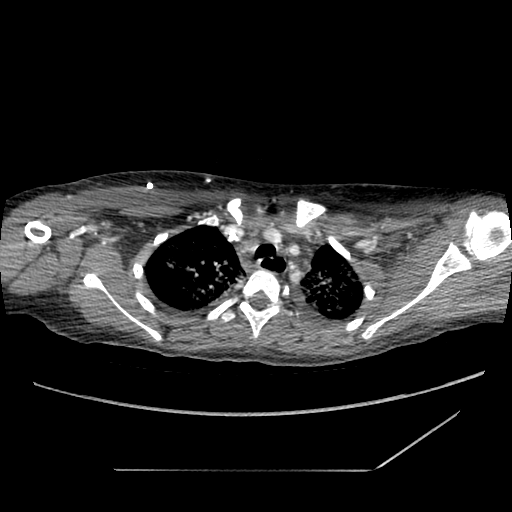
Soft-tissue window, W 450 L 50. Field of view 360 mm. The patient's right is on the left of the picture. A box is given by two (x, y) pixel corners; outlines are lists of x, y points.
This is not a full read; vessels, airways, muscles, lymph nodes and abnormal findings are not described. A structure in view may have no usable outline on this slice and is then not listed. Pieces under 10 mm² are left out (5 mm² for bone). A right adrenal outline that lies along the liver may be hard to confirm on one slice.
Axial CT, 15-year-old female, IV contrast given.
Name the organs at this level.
Right lung, spinal canal, esophagus and left lung.
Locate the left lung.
Outline (325, 245) (330, 246) (346, 261) (362, 288) (362, 297) (358, 307) (342, 318) (324, 315) (316, 304) (308, 299) (311, 289) (312, 259) (315, 252).
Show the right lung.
Outline (200, 225) (217, 228) (233, 246) (239, 262) (238, 273) (234, 281) (206, 305) (181, 310) (164, 303) (154, 294) (146, 279) (145, 265) (153, 252) (169, 238).
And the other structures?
- Spinal canal: (252, 294)-(266, 306)
- Esophagus: (257, 256)-(287, 274)
- Bones: (24, 221)-(51, 243); outline (89, 273) (93, 273) (96, 275) (106, 291) (122, 309) (144, 325) (155, 330) (159, 334) (160, 339) (155, 339) (144, 328) (134, 321) (132, 321) (118, 308) (103, 290) (96, 287) (86, 287) (83, 282) (83, 279); (133, 263)-(142, 278); (136, 292)-(153, 313); (154, 233)-(167, 245); (199, 216)-(217, 225); outline (234, 299) (235, 301) (224, 310) (225, 312) (231, 312) (233, 314) (233, 317) (225, 321) (222, 315) (220, 314) (214, 319) (208, 319) (208, 315) (211, 311) (226, 300); outline (236, 198) (238, 198) (240, 201) (238, 208) (242, 214) (241, 223) (239, 225) (227, 208) (228, 203); outline (259, 270) (271, 274) (276, 279) (279, 286) (278, 300) (276, 305) (278, 306) (279, 310) (276, 314) (271, 316) (266, 321) (255, 337) (249, 320) (239, 306) (242, 302) (247, 302) (253, 310) (260, 312) (269, 308) (273, 303) (262, 289) (259, 289) (250, 296) (246, 296) (243, 292) (243, 288) (250, 277); (283, 286)-(288, 294); (296, 200)-(324, 227); outline (330, 236) (332, 236) (349, 253) (349, 259) (338, 252) (330, 244) (328, 240); (346, 318)-(363, 330); outline (450, 243) (456, 246) (460, 253) (469, 261) (470, 267) (468, 269) (456, 271) (450, 274) (427, 295) (401, 313) (386, 320) (368, 338) (363, 337) (362, 334) (369, 326) (391, 315) (422, 292) (427, 286) (438, 260) (448, 249); (364, 285)-(374, 299); (464, 211)-(510, 260)
- Skin surface: outline (138, 170) (201, 172) (272, 184) (367, 183) (474, 188) (495, 192) (503, 199) (510, 214) (511, 278) (505, 310) (497, 321) (491, 323) (472, 325) (363, 359) (322, 367) (267, 365) (251, 360) (209, 361) (170, 357) (121, 345) (82, 343) (52, 331) (32, 317) (11, 312) (2, 298) (0, 279) (1, 216) (9, 200) (40, 186)